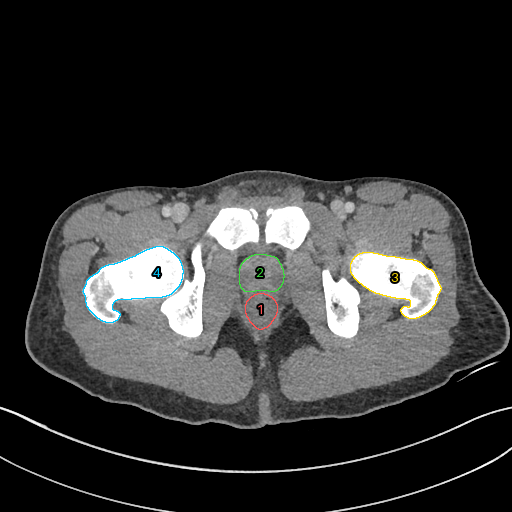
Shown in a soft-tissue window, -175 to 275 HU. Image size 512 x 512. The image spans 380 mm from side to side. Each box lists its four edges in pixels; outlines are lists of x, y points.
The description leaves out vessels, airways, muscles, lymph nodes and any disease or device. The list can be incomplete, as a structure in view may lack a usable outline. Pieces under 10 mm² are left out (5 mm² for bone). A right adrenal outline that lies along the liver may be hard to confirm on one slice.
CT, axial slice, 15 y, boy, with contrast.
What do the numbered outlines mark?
1: rectum
2: prostate
3: left proximal femur
4: right proximal femur
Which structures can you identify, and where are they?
[{"structure": "right proximal femur", "location": ["outline (155, 246) (163, 246) (179, 258) (183, 269) (179, 286) (171, 294) (162, 297) (118, 299) (112, 305) (112, 308) (120, 313) (117, 320) (105, 322) (97, 318) (86, 306) (82, 291) (86, 280) (105, 265) (119, 262)"]},
{"structure": "prostate", "location": ["left=239, top=254, right=284, bottom=291"]},
{"structure": "rectum", "location": ["left=245, top=293, right=277, bottom=329"]},
{"structure": "left proximal femur", "location": ["outline (362, 252) (413, 259) (431, 269) (441, 287) (432, 308) (419, 317) (408, 318) (400, 311) (403, 306) (410, 305) (408, 299) (375, 293) (359, 283) (350, 272) (350, 263) (354, 256)"]},
{"structure": "other bones", "location": ["outline (198, 244) (200, 245) (201, 264) (205, 274) (202, 292) (202, 330) (200, 334) (195, 337) (187, 337) (177, 333) (170, 327) (166, 315) (160, 308) (168, 296) (182, 288) (186, 280) (190, 282) (194, 278) (195, 269) (191, 258) (192, 252)", "left=207, top=207, right=259, bottom=250", "left=265, top=206, right=309, bottom=250", "left=322, top=270, right=360, bottom=337"]},
{"structure": "skin surface", "location": ["outline (254, 170) (286, 172) (316, 180) (399, 178) (425, 184) (444, 194) (463, 217) (480, 279) (510, 322) (511, 335) (507, 346) (492, 360) (455, 376) (438, 389) (395, 405) (357, 417) (308, 419) (250, 429) (223, 423) (191, 425) (132, 405) (105, 401) (53, 375) (31, 357) (25, 339) (28, 311) (46, 241) (55, 222) (68, 207) (87, 196) (118, 188) (158, 186) (181, 189)"]}]